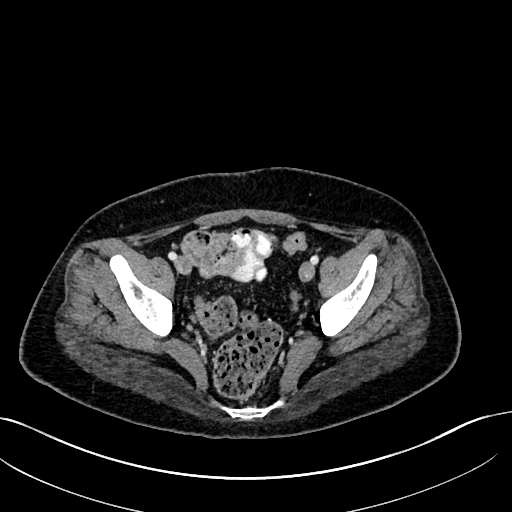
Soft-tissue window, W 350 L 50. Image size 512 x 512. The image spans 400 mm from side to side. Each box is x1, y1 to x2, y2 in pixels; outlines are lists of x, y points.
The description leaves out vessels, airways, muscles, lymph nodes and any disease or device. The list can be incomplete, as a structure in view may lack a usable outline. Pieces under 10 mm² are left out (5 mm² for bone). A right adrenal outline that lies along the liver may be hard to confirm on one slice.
CT, axial slice, 16 y, boy, contrast given.
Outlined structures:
Small intestine: outline [241, 227, 271, 232, 278, 238, 277, 246, 264, 259, 267, 270, 265, 279, 261, 282, 255, 279, 240, 282, 221, 274, 210, 279, 202, 278, 198, 268, 182, 252, 182, 238, 192, 230, 215, 234, 229, 233]
Large intestine: outline [196, 294, 202, 295, 203, 299, 207, 302, 213, 302, 221, 295, 229, 295, 233, 298, 239, 313, 243, 310, 250, 310, 257, 315, 259, 320, 243, 329, 236, 325, 233, 329, 226, 331, 218, 337, 213, 339, 210, 338, 200, 324, 195, 312, 194, 296]; x1=282 y1=231 x2=307 y2=255; x1=289 y1=289 x2=302 y2=312
Rectum: outline [264, 321, 277, 323, 283, 335, 279, 348, 261, 381, 256, 389, 243, 399, 231, 399, 221, 395, 215, 390, 212, 379, 214, 357, 219, 346, 233, 335]
Bones: outline [115, 255, 120, 255, 124, 258, 132, 273, 142, 284, 155, 290, 171, 302, 172, 326, 165, 335, 158, 335, 148, 329, 130, 309, 115, 274, 110, 267, 110, 260]; outline [279, 401, 281, 402, 280, 404, 270, 409, 264, 415, 260, 417, 253, 416, 248, 419, 240, 416, 233, 417, 223, 408, 229, 408, 232, 410, 241, 410, 247, 408, 261, 409, 272, 406]; outline [371, 254, 376, 257, 377, 262, 373, 284, 366, 300, 342, 329, 334, 335, 326, 335, 322, 331, 320, 323, 320, 308, 355, 279, 364, 260]
Skin surface: outline [274, 166, 312, 170, 368, 186, 394, 198, 414, 215, 451, 291, 461, 326, 457, 358, 438, 381, 392, 407, 322, 431, 271, 439, 206, 439, 154, 429, 107, 415, 55, 391, 26, 372, 18, 353, 24, 325, 52, 267, 87, 218, 113, 202, 178, 178]